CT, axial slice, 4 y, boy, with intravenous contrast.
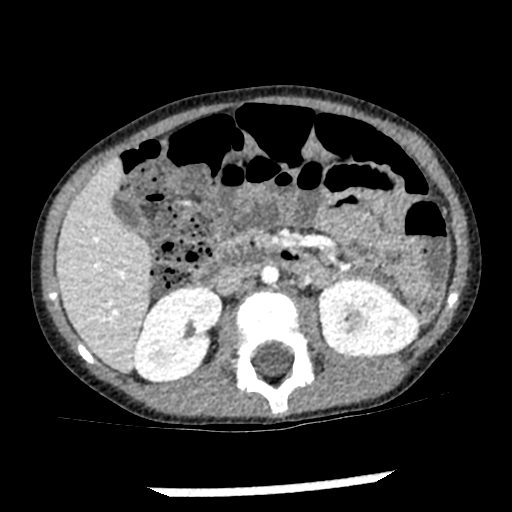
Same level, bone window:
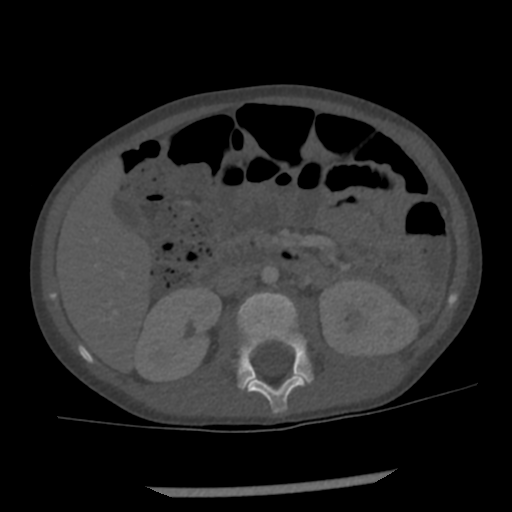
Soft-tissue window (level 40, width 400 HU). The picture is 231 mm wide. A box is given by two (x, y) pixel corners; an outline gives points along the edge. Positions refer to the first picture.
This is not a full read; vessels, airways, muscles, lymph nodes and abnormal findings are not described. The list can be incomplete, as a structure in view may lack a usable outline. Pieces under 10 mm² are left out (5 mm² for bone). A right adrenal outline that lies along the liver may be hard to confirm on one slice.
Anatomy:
| Label | Position |
|---|---|
| Liver | outline (116, 157) (120, 178) (108, 201) (109, 215) (138, 235) (149, 252) (148, 301) (135, 341) (133, 367) (128, 373) (102, 360) (77, 332) (64, 306) (56, 267) (62, 224) (70, 206) (88, 182); 25.9 cm² |
| Gallbladder | (110, 197)-(143, 231); 1.6 cm² |
| Large intestine | outline (246, 101) (310, 106) (370, 122) (412, 156) (425, 176) (430, 192) (419, 196) (390, 190) (347, 188) (330, 193) (322, 184) (324, 166) (316, 159) (308, 159) (293, 170) (260, 153) (254, 153) (242, 163) (227, 161) (215, 183) (203, 192) (203, 201) (217, 216) (220, 227) (214, 254) (196, 274) (192, 285) (174, 289) (152, 301) (149, 288) (151, 251) (143, 236) (145, 217) (134, 203) (118, 193) (123, 174) (120, 153) (144, 139) (165, 136) (187, 122) (230, 110); (404, 283)-(444, 328); 52.9 cm² |
| Right kidney | outline (191, 287) (211, 291) (221, 305) (209, 332) (209, 345) (203, 359) (191, 373) (176, 379) (153, 381) (143, 377) (136, 369) (134, 356) (149, 311) (167, 295); 12.1 cm² |
| Duodenum | outline (253, 233) (263, 234) (279, 244) (298, 248) (303, 255) (303, 261) (293, 268) (267, 264) (249, 277) (225, 274) (212, 288) (198, 285) (196, 282) (198, 274) (214, 260) (218, 250) (225, 243); 6.4 cm² |
| Small intestine | outline (256, 154) (288, 172) (297, 171) (311, 160) (318, 162) (322, 167) (321, 187) (332, 195) (361, 189) (433, 198) (443, 211) (451, 240) (445, 287) (419, 281) (400, 301) (380, 284) (364, 278) (341, 279) (321, 288) (311, 286) (292, 271) (305, 263) (306, 251) (324, 265) (341, 272) (347, 272) (353, 266) (335, 241) (318, 231) (289, 227) (270, 231) (251, 228) (223, 240) (221, 220) (206, 202) (205, 193) (219, 181) (227, 164) (244, 164); 38.3 cm² |
| Spinal canal | (253, 341)-(293, 377) |
| Left kidney | outline (348, 280) (366, 281) (381, 287) (411, 313) (418, 321) (418, 331) (412, 342) (395, 352) (370, 356) (348, 355) (332, 348) (322, 333) (320, 295) (327, 287); 12.1 cm² |
| Bones | (78, 345)-(93, 362); outline (260, 292) (279, 293) (293, 303) (297, 326) (292, 330) (306, 340) (306, 352) (313, 375) (309, 383) (297, 386) (289, 393) (287, 408) (277, 413) (272, 411) (269, 401) (262, 394) (238, 387) (238, 352) (244, 341) (244, 335) (237, 323) (238, 311) (247, 298) with a hole (267, 339) (284, 342) (293, 349) (295, 355) (292, 375) (277, 389) (259, 380) (249, 361) (252, 350); (448, 293)-(457, 306) |
| Skin surface | outline (275, 86) (328, 90) (379, 106) (411, 123) (438, 148) (463, 186) (477, 225) (481, 267) (473, 305) (453, 339) (419, 378) (403, 393) (379, 406) (322, 419) (271, 425) (178, 425) (139, 417) (78, 378) (59, 359) (44, 336) (34, 308) (30, 273) (33, 239) (42, 209) (59, 180) (80, 156) (141, 116) (191, 96) |